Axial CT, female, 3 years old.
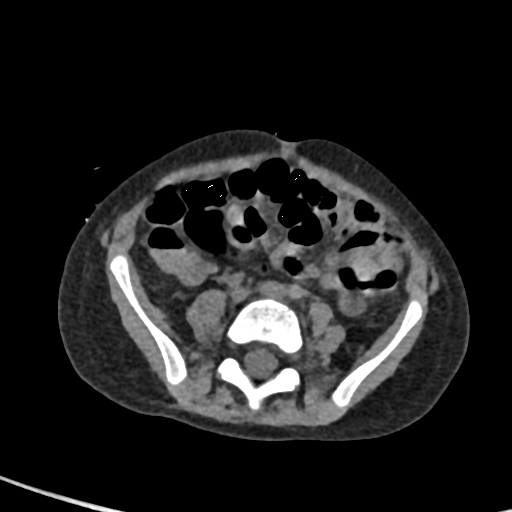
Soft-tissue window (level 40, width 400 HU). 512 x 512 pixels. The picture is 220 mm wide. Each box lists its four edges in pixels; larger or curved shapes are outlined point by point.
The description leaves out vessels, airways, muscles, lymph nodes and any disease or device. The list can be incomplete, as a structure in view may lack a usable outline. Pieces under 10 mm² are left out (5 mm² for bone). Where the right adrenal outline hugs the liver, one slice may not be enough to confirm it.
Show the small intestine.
Outline (275, 157) (291, 158) (321, 180) (373, 205) (403, 242) (403, 270) (400, 272) (384, 266) (370, 277) (361, 278) (354, 265) (342, 264) (335, 272) (338, 288) (329, 289) (314, 279) (295, 279) (282, 274) (275, 269) (265, 249) (233, 247) (223, 228) (226, 217) (220, 208) (190, 208) (176, 223) (151, 223) (142, 214) (148, 199) (164, 186).
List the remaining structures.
- Large intestine: outline (157, 225) (170, 225) (193, 251) (203, 259) (220, 267) (198, 286) (191, 287) (186, 285) (164, 270) (153, 259) (141, 242) (142, 237) (150, 228); left=182, top=209, right=227, bottom=255; left=253, top=261, right=271, bottom=275; left=338, top=266, right=399, bottom=317
- Skeleton: outline (118, 256) (123, 257) (126, 261) (129, 282) (138, 305) (153, 325) (172, 342) (183, 360) (186, 373) (185, 376) (177, 383) (172, 383) (168, 380) (164, 358) (154, 336) (130, 303) (110, 267) (112, 261); outline (228, 358) (233, 359) (237, 363) (238, 367) (254, 389) (257, 389) (273, 380) (286, 368) (293, 369) (297, 373) (299, 381) (291, 390) (277, 391) (262, 397) (258, 401) (258, 406) (253, 408) (251, 407) (250, 401) (246, 394) (237, 385) (225, 380) (218, 370) (220, 365); outline (261, 300) (273, 300) (285, 306) (294, 314) (301, 339) (301, 344) (295, 351) (287, 352) (272, 341) (251, 339) (239, 343) (229, 336) (228, 332) (239, 314) (250, 304); outline (413, 301) (417, 302) (421, 309) (421, 315) (417, 321) (406, 332) (395, 347) (363, 378) (353, 391) (348, 402) (342, 406) (338, 405) (335, 402) (333, 395) (340, 384) (352, 372) (379, 355) (389, 345) (399, 331) (408, 308)
- Outer skin contour: outline (230, 129) (260, 130) (294, 140) (324, 139) (353, 150) (397, 185) (445, 243) (465, 289) (469, 313) (468, 341) (461, 364) (444, 392) (413, 423) (386, 435) (359, 440) (239, 439) (123, 407) (90, 386) (73, 367) (60, 334) (58, 293) (68, 252) (82, 225) (106, 195) (144, 165) (190, 140)